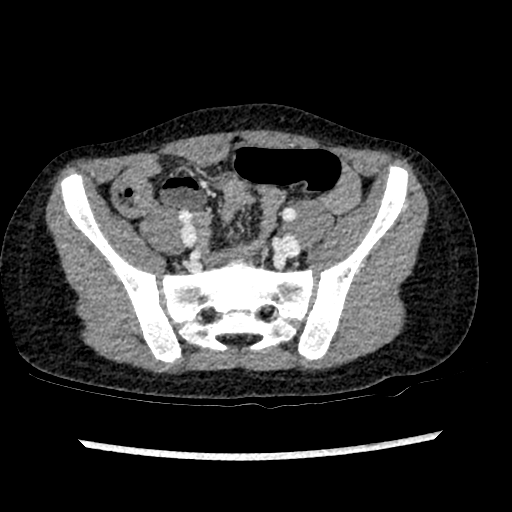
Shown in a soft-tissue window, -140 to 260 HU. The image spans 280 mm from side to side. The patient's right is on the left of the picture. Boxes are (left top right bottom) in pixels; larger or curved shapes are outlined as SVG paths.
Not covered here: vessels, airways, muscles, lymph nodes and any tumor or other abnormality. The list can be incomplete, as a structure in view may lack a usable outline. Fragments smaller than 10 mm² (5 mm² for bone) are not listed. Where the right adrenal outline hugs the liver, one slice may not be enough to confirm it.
Pediatric CT, axial slice, 9-year-old boy, with intravenous contrast.
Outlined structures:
- Small intestine: outline M150 156L157 158L160 167L159 173L148 179L156 198L168 174L186 173L197 180L209 202L213 224L210 246L213 250L242 246L258 231L262 217V209L255 201L245 206L230 223L221 221L220 210L225 198L212 182L223 172L230 171L248 184L285 190L287 196L277 210L276 225L261 250L251 257L205 262L200 256L194 217L188 208L159 204L141 218H127L121 214L138 204L139 192L134 184L117 177L129 166Z; outline M227 145H229L230 147V153L223 161L216 165L199 166L189 159L192 156L210 153Z; outline M345 161L353 168L359 177L361 182V198L359 203L353 209L343 215L337 216L329 211L317 197L320 194L331 191L338 184L343 174Z; 26.3 cm²
- Large intestine: (110 182 137 210); outline M238 145L331 150L342 163L341 175L336 185L326 192H306L299 183L284 187L251 183L239 177L232 169V155Z; 14.4 cm²
- Bones: outline M72 174L81 176L95 222L111 248L134 268L155 276L160 307L180 349V356L173 361L167 362L155 357L143 336L128 293L113 266L66 211L61 182Z; outline M233 262L272 273L311 270L313 285L306 312L301 319H284L295 329L288 339L255 350L251 346L262 340L260 333L224 332L217 334L215 339L226 348L216 350L194 343L179 332L186 322L174 321L168 312L162 290L164 277L206 275Z with a hole M264 304H273L279 311V317L268 324L257 320L253 313Z with a hole M205 306H213L219 312L218 322L204 326L192 320Z; outline M391 166L400 167L407 172L405 206L360 262L325 353L316 359H309L299 352L298 345L317 295L320 274L352 254L369 231L380 208Z
- Skin surface: outline M258 103L294 107L352 130L404 144L423 155L442 174L465 210L477 252L476 304L469 328L458 347L440 364L423 373L395 377L359 391L321 397L225 400L155 397L67 381L32 366L18 348L1 298L0 249L2 233L44 167L68 150L124 138L194 110Z